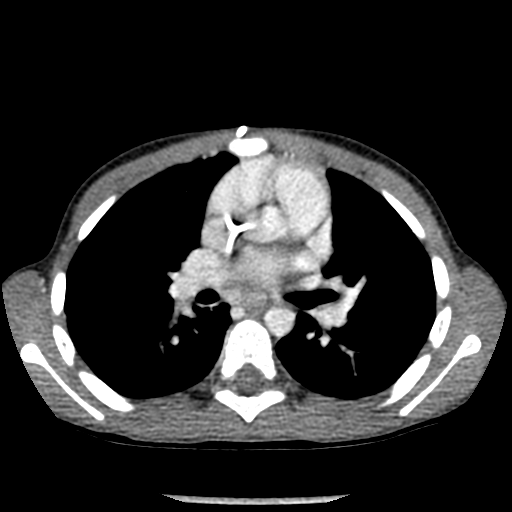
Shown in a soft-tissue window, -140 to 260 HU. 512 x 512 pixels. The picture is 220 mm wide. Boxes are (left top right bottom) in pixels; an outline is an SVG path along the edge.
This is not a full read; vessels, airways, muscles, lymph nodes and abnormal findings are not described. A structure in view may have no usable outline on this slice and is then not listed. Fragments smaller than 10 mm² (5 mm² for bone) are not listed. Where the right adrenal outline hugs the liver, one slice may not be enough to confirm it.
Axial CT, 5-year-old male, IV and oral contrast given.
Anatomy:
Spinal canal: (234 367 261 393)
Right lung: outline M222 152L236 161L218 178L207 196L198 244L176 269L166 272L170 280L167 293L173 300V307L164 328L168 333L181 317L196 318V307L211 311L226 304L230 322L223 334L219 354L209 371L184 389L152 397L124 395L93 371L74 344L64 309L70 263L102 217L130 190L170 168L213 158Z; (197 290 217 303)
Left lung: outline M329 170L362 182L397 213L427 254L435 289L433 322L411 362L385 388L351 398L328 395L305 386L288 371L276 353L277 343L293 330L300 312L316 323L305 337L315 339L322 348L326 347L333 339V329L348 322V313L367 281L366 275L362 274L349 285L342 273L328 277L323 273L335 251Z with a hole M338 343L356 351L353 365L338 348Z; (287 290 336 309)
Heart: outline M280 153L296 157L326 184L331 215V254L319 267L321 279L313 289H293L275 297L228 302L216 291L201 260V235L208 201L219 180L235 165L263 154Z
Esophagus: (243 300 267 317)
Skeleton: outline M28 343H33L37 346L47 363L62 381L82 400L87 402L101 413L103 415L102 419H96L80 405L43 366L36 363L27 362L23 359L21 355V349L24 345Z; (51 274 65 313); (53 326 74 364); outline M111 197L114 199L112 204L99 218L90 231L80 239L78 237V234L82 224L95 210Z; outline M82 372L91 374L99 379L129 404L131 408L127 411H122L114 409L99 400L83 383L79 375Z; outline M225 390H229L239 397L243 396L247 398L257 397L265 391H278L281 392L283 397L279 401L261 410L250 421H246L234 409L221 402L216 397L217 392Z; (222 319 275 378); (229 138 267 156); outline M384 192L393 196L414 216L424 230V235L422 237L417 235L413 231L400 214L386 199L383 193Z; outline M425 355L429 356V362L419 379L403 396L393 402L388 403L387 401L393 395L395 384L400 377L415 361Z; outline M470 334L475 335L479 339L481 344L480 348L475 353L461 357L422 400L416 404L407 414L401 415L400 410L423 391L443 371L452 360L464 339Z; (430 307 451 347); (432 257 450 296)
Outer skin contour: outline M237 126L297 127L346 136L398 162L427 188L459 244L490 274L505 299V313L490 357L472 391L457 407L423 423L356 441L196 444L144 442L91 431L67 422L50 407L18 350L1 304V284L50 247L78 188L109 160L135 146L165 136Z